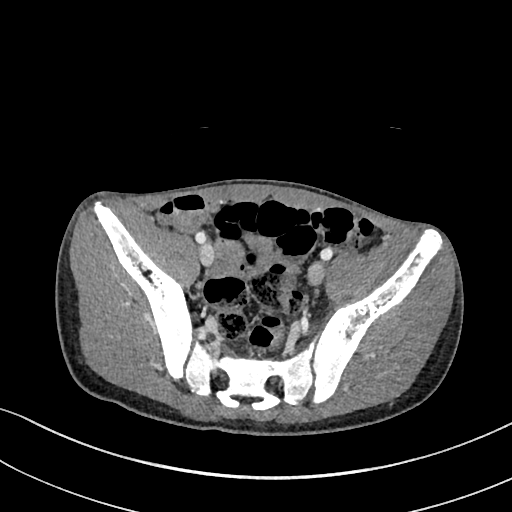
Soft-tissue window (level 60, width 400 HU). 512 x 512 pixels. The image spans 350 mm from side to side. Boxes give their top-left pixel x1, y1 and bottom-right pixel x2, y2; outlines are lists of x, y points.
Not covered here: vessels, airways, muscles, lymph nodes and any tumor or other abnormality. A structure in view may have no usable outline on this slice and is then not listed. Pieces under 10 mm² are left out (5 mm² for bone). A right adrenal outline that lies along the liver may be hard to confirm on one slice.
Pediatric CT, axial slice, male aged 16, with contrast.
On this slice:
- Small intestine: outline [190, 193, 219, 202, 274, 198, 290, 206, 308, 208, 309, 224, 317, 235, 317, 244, 301, 266, 280, 259, 245, 277, 211, 275, 215, 258, 215, 230, 211, 225, 180, 231, 156, 221, 156, 210, 160, 205, 175, 196]; 39.2 cm²
- Large intestine: outline [276, 261, 291, 262, 299, 268, 296, 288, 304, 295, 303, 307, 297, 315, 282, 316, 283, 344, 270, 352, 252, 347, 244, 335, 235, 341, 225, 339, 218, 329, 215, 310, 201, 297, 204, 280, 224, 276, 246, 279]; outline [327, 206, 345, 207, 352, 210, 358, 217, 368, 218, 376, 226, 372, 240, 367, 245, 353, 249, 332, 244, 322, 244, 320, 233, 310, 223, 309, 213, 313, 209]; 39.0 cm²
- Bones: outline [96, 202, 109, 208, 141, 250, 182, 289, 190, 318, 191, 341, 181, 377, 175, 378, 168, 371, 147, 296, 120, 263, 94, 209]; outline [196, 343, 212, 361, 218, 362, 226, 357, 282, 362, 296, 357, 313, 343, 308, 361, 311, 383, 305, 394, 296, 399, 296, 403, 291, 404, 284, 399, 283, 378, 273, 374, 267, 377, 263, 389, 279, 400, 275, 405, 263, 410, 254, 409, 252, 404, 261, 402, 264, 399, 262, 396, 233, 393, 229, 397, 238, 405, 226, 406, 217, 396, 219, 391, 225, 391, 230, 386, 230, 377, 221, 367, 215, 366, 209, 371, 209, 392, 206, 395, 192, 391, 186, 377, 186, 368]; outline [428, 229, 440, 236, 440, 247, 401, 301, 380, 314, 368, 326, 345, 365, 333, 393, 323, 401, 314, 401, 314, 357, 320, 336, 330, 318, 340, 308, 367, 297, 385, 283, 408, 258]
- Skin surface: outline [238, 178, 313, 186, 394, 218, 429, 224, 446, 236, 461, 274, 463, 317, 451, 364, 439, 385, 425, 400, 400, 415, 355, 431, 266, 439, 220, 431, 195, 431, 156, 421, 99, 399, 75, 381, 60, 346, 55, 285, 62, 239, 78, 206, 98, 192, 184, 192, 203, 184]